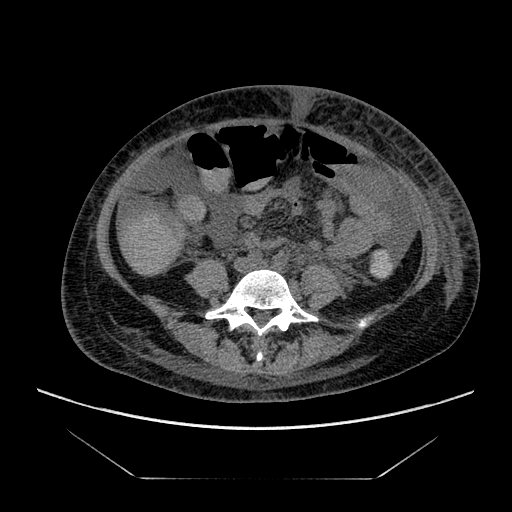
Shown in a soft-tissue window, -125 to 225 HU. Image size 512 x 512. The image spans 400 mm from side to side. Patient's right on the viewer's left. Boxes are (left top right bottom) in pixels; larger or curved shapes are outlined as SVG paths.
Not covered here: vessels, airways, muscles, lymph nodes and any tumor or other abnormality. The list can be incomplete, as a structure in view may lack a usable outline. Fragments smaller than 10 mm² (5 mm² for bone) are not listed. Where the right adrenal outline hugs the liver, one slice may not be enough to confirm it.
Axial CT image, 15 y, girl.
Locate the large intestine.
Outline M185 196H196L203 202L202 217L184 229L185 245L172 265L154 276L141 275L131 267L120 251L116 236L118 220L133 210L165 208Z; outline M258 123L298 126L299 155L281 161L276 176L258 189H240L232 180L229 190L224 193L205 191L192 165L186 144L188 136L223 126Z; (368 248 393 278).
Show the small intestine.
Outline M295 174L299 177L301 183V216H291L290 201L285 197L279 196L269 199L264 204L261 214L258 216L250 215L242 209L241 199L243 196L267 188L272 184L282 186L289 177Z; (244 230 287 251); outline M303 128L351 148L378 166L391 186L392 200L387 211L391 224L386 237L351 259H331L308 245L309 240L319 239L326 248L331 241L320 228L321 213L316 202L327 182L312 172L300 157Z.
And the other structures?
- Skeleton: outline M257 270H269L280 275L297 305L316 319L292 321L285 330L272 325L259 333L255 327L247 323L232 327L225 318H208L206 316L209 312L220 308L228 300L245 276Z with a hole M249 305L261 308L279 307L281 312L265 326L258 328L244 310Z; (257 354 261 359)
- Outer skin contour: outline M263 84L323 88L366 102L401 123L434 155L469 211L479 247L477 296L463 330L444 351L395 377L345 393L301 401L251 404L211 401L181 395L99 365L72 338L64 319L61 299L68 243L90 189L115 154L164 114L206 94Z